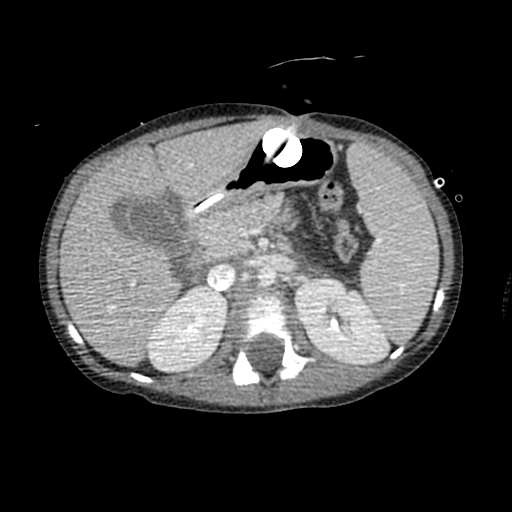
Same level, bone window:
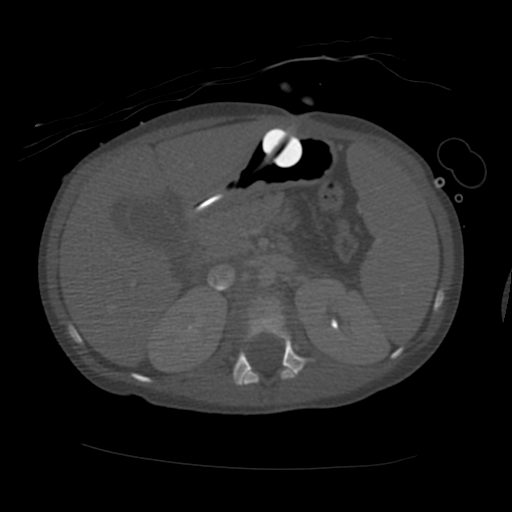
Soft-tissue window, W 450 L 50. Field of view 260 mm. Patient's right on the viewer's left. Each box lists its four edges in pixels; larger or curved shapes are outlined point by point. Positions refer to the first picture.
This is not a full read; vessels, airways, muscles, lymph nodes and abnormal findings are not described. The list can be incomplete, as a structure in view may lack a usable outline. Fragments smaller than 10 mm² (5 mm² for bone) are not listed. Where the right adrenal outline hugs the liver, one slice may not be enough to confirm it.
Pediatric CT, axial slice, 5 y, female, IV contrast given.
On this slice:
- Spinal canal: left=249, top=338, right=282, bottom=372
- Liver: outline (247, 120) (274, 122) (257, 134) (237, 165) (204, 194) (184, 199) (174, 192) (128, 193) (112, 200) (108, 214) (116, 232) (163, 254) (179, 281) (177, 295) (155, 315) (145, 332) (142, 361) (132, 365) (116, 363) (101, 353) (80, 330) (62, 290) (59, 267) (61, 241) (80, 192) (104, 162) (121, 152) (187, 132); 54.5 cm²
- Gallbladder: outline (164, 194) (175, 196) (181, 202) (187, 215) (192, 252) (184, 260) (175, 260) (156, 247) (123, 235) (117, 230) (112, 220) (111, 209) (120, 200) (127, 197) (150, 197); 9.7 cm²
- Spleen: outline (355, 142) (377, 148) (408, 174) (423, 198) (435, 230) (438, 268) (433, 293) (421, 324) (408, 340) (400, 344) (392, 340) (361, 288) (360, 273) (372, 247) (372, 238) (359, 208) (347, 163) (348, 146); 30.5 cm²
- Stomach: outline (275, 128) (295, 130) (330, 140) (337, 151) (332, 169) (317, 183) (290, 185) (244, 202) (230, 201) (221, 192) (222, 183) (240, 167) (256, 141); 14.0 cm²
- Pancreas: outline (271, 194) (281, 195) (288, 200) (295, 212) (293, 226) (255, 228) (240, 239) (222, 246) (213, 245) (203, 237) (202, 226) (210, 218) (227, 210) (250, 204); 7.2 cm²
- Duodenum: left=190, top=193, right=221, bottom=213
- Large intestine: left=318, top=175, right=343, bottom=214; left=337, top=233, right=357, bottom=263; 3.3 cm²
- Right kidney: outline (195, 286) (214, 288) (227, 302) (226, 317) (217, 346) (207, 360) (191, 369) (171, 373) (159, 371) (148, 358) (149, 335) (172, 304); 13.0 cm²
- Left kidney: outline (320, 276) (335, 278) (347, 284) (363, 299) (390, 343) (389, 352) (383, 360) (371, 365) (347, 364) (329, 357) (311, 343) (296, 310) (294, 296) (304, 280); 15.3 cm²
- Bones: left=68, top=324, right=82, bottom=343; left=131, top=373, right=151, bottom=382; left=233, top=352, right=259, bottom=385; outline (273, 306) (276, 306) (274, 310) (276, 312) (279, 310) (279, 314) (283, 316) (283, 324) (280, 328) (289, 336) (293, 351) (298, 356) (308, 359) (304, 363) (303, 367) (292, 378) (284, 379) (280, 375) (280, 372) (285, 368) (282, 364) (283, 354) (285, 350) (285, 339) (265, 330) (252, 334) (250, 329) (251, 325) (249, 322) (255, 317) (257, 318) (258, 315) (263, 313) (266, 309) (269, 309); left=390, top=347, right=403, bottom=358; left=434, top=290, right=443, bottom=310
- Skin surface: outline (214, 102) (265, 104) (299, 116) (318, 112) (328, 117) (340, 114) (359, 118) (398, 138) (431, 169) (457, 217) (463, 248) (463, 273) (457, 306) (447, 331) (435, 350) (412, 373) (388, 387) (343, 405) (273, 413) (212, 413) (168, 407) (134, 395) (109, 391) (91, 381) (66, 354) (46, 315) (38, 277) (44, 226) (64, 179) (81, 160) (113, 138) (169, 112)